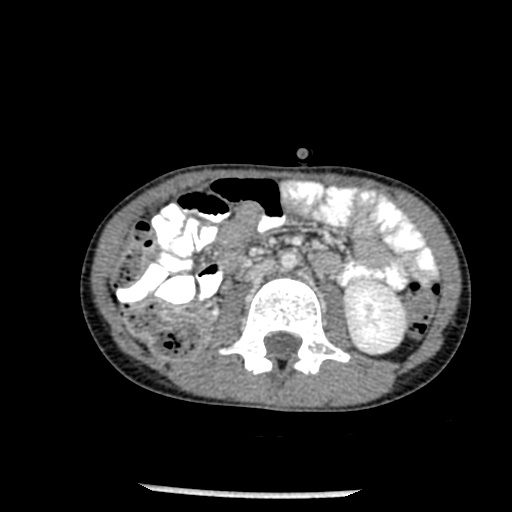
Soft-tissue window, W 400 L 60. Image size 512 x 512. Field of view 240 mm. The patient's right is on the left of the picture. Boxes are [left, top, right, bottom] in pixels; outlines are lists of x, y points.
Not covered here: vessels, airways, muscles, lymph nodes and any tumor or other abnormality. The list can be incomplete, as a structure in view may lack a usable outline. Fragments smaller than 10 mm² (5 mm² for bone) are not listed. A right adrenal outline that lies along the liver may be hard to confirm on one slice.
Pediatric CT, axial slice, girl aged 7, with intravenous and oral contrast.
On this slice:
Small bowel: outline 260,176 285,177 332,187 369,188 378,192 393,203 425,239 435,257 439,275 412,279 399,289 373,277 356,277 344,286 316,267 316,259 323,252 350,254 344,236 317,217 293,216 256,234 243,251 237,269 222,279 201,307 166,299 122,301 116,296 115,291 130,288 156,259 158,236 152,220 162,208 208,180. Large bowel at outline 143,219 151,225 155,235 155,248 151,262 134,281 125,286 115,288 112,286 112,279 126,235 136,222; outline 144,302 160,302 181,308 196,307 206,311 211,320 211,331 204,352 189,361 171,361 152,353 128,331 120,315 122,305; outline 434,278 438,278 441,283 437,306 426,334 421,339 414,340 408,335 409,314 401,294 404,288 413,282 427,282. Left kidney at outline 364,279 375,280 387,286 398,297 405,310 405,329 401,339 392,349 380,354 369,354 360,350 353,342 348,328 344,294 349,284. Bone: outline 273,280 299,281 313,291 320,305 323,333 334,347 349,356 346,362 325,359 315,373 304,373 294,366 300,359 298,350 302,338 286,330 270,331 263,338 266,350 264,357 271,362 271,368 267,371 255,374 245,367 241,354 220,352 231,348 240,339 252,299 265,284. Body surface (skin): outline 322,163 359,168 399,180 433,202 453,228 469,271 470,310 456,351 434,378 399,399 375,407 345,412 291,412 176,399 134,383 109,362 86,323 80,279 84,257 96,229 121,200 154,178 189,166 275,167 294,164 317,166.